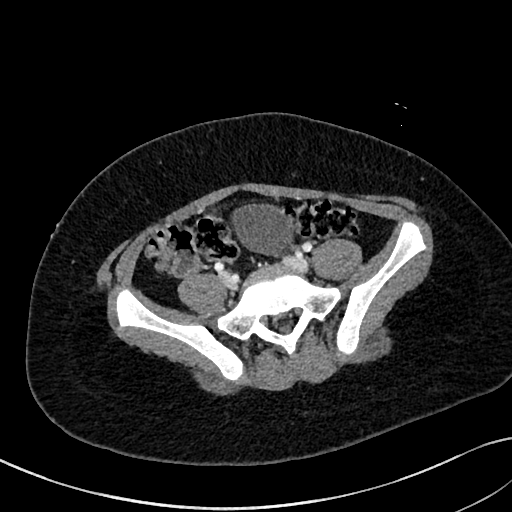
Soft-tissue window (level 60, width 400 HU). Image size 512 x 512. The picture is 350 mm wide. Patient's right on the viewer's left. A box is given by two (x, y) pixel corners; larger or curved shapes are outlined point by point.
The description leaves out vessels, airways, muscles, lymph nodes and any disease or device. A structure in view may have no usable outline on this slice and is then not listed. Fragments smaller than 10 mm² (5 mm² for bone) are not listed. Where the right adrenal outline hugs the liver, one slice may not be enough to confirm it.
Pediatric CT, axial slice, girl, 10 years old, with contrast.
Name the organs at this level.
Large intestine, small intestine and urinary bladder.
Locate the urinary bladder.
Outline (251, 203) (271, 204) (293, 220) (294, 237) (290, 246) (282, 254) (267, 255) (253, 251) (243, 245) (235, 235) (230, 224) (231, 215) (236, 208).
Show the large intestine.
Outline (146, 244) (150, 254) (164, 271) (163, 273) (158, 273) (154, 264) (144, 255) (144, 248); outline (205, 214) (218, 216) (226, 222) (234, 240) (240, 248) (240, 254) (235, 261) (227, 263) (217, 260) (205, 260) (195, 248) (193, 244) (193, 235) (196, 221) (200, 216); outline (323, 198) (328, 198) (340, 206) (350, 207) (358, 212) (357, 223) (361, 232) (358, 238) (350, 235) (315, 238) (302, 237) (296, 230) (297, 223) (295, 218) (278, 207) (278, 204) (298, 205) (305, 200).
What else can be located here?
Small intestine: outline (170, 223) (180, 223) (191, 228) (191, 247) (200, 262) (200, 267) (197, 270) (184, 277) (178, 277) (168, 272) (150, 249) (149, 238) (151, 234) (158, 228)
Bones: outline (124, 290) (127, 290) (152, 313) (166, 321) (180, 325) (203, 326) (218, 342) (240, 360) (242, 364) (241, 374) (236, 379) (226, 377) (209, 358) (176, 337) (144, 327) (121, 326) (116, 302) (119, 294); outline (285, 275) (298, 276) (313, 286) (336, 288) (340, 294) (322, 319) (312, 317) (308, 321) (291, 353) (282, 345) (268, 341) (254, 332) (242, 339) (218, 327) (218, 319) (239, 303) (248, 287) with a hole (298, 306) (303, 309) (302, 314) (292, 332) (287, 335) (268, 330) (258, 320) (261, 315) (275, 314); outline (405, 222) (410, 222) (418, 228) (425, 247) (400, 266) (377, 291) (362, 318) (357, 344) (353, 351) (346, 353) (338, 347) (337, 334) (352, 289) (373, 277) (388, 260)
Skin surface: outline (260, 112) (283, 112) (328, 122) (363, 132) (419, 156) (450, 178) (510, 238) (510, 380) (453, 409) (418, 419) (349, 447) (266, 467) (163, 465) (129, 459) (81, 443) (43, 412) (32, 394) (26, 373) (26, 334) (32, 285) (55, 227) (82, 189) (108, 165) (135, 147) (194, 124)